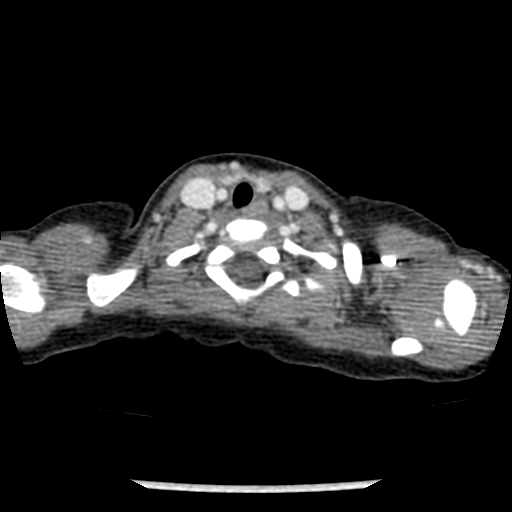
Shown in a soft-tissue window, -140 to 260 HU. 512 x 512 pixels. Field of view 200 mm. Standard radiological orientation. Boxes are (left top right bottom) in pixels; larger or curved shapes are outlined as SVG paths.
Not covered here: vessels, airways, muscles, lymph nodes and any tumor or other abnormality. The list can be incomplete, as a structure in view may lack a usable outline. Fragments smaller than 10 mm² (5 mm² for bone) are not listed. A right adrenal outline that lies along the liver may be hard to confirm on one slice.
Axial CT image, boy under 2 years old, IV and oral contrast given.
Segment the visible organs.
- Spinal canal: (232 257 262 284)
- Esophagus: (244 199 268 216)
- Skeleton: (1 264 44 312); (87 269 135 306); (167 243 200 266); outline M219 245H224L233 252L219 265L228 278L238 287L247 290H257L266 282L268 276L274 271L280 272L283 275V278L268 286L258 294L252 295L246 300L237 301L227 291L216 283L206 272V267L209 264L208 256Z; (226 219 266 242); (257 246 279 263); outline M286 238L308 252L327 253L336 261L335 266L331 269H328L309 255L302 253L294 254L288 251L283 246L284 240Z; (283 281 298 295); (343 243 361 283); (392 337 421 355); (443 280 476 334)
- Outer skin contour: outline M218 153H248L277 159L298 166L342 191L402 204L430 218L460 242L509 268L506 304L510 308L484 366L471 377L454 382L361 380L293 365L243 347L206 345L174 337L118 340L45 359L27 357L18 347L1 309V305H5L0 282L1 232L27 226L57 210L84 202H139L182 165Z